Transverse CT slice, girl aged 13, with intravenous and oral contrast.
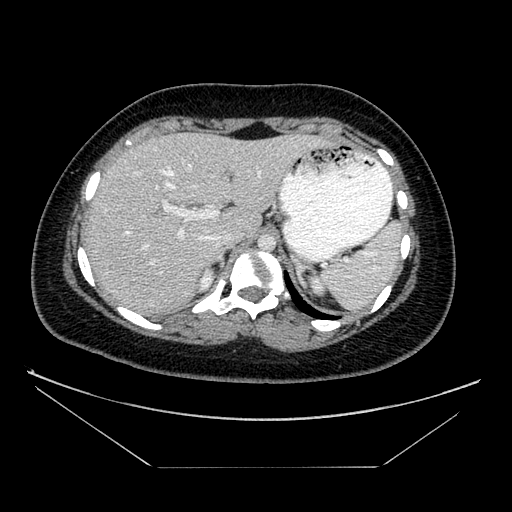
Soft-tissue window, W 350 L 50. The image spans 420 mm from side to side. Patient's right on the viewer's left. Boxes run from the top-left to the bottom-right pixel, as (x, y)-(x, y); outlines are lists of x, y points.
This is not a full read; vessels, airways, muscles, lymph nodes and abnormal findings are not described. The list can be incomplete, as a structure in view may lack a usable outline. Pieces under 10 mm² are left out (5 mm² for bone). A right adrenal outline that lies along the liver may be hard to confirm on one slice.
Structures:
[{"structure": "spinal canal", "location": ["(241, 286)-(262, 301)"]},
{"structure": "left lung", "location": ["outline (289, 282) (305, 303) (318, 312) (324, 314) (326, 317) (315, 317) (301, 310) (292, 298) (292, 295) (288, 288)"], "area": "2.5 cm²"},
{"structure": "liver", "location": ["outline (175, 133) (204, 133) (240, 140) (308, 134) (335, 141) (314, 146) (290, 162) (257, 227) (235, 244) (223, 246) (210, 259) (196, 278) (192, 295) (183, 307) (162, 315) (148, 316) (116, 302) (100, 286) (86, 251) (84, 228) (94, 192) (106, 168) (133, 146)"], "area": "176.2 cm²"},
{"structure": "spleen", "location": ["outline (394, 219) (399, 221) (401, 233) (396, 262) (389, 278) (368, 304) (355, 310) (346, 309) (328, 288) (321, 274) (322, 268) (342, 256) (363, 248)"], "area": "26.4 cm²"},
{"structure": "stomach", "location": ["outline (334, 143) (358, 148) (384, 165) (392, 184) (392, 206) (387, 220) (372, 237) (311, 265) (299, 259) (284, 240) (276, 210) (276, 194) (286, 171) (296, 159) (318, 146)"], "area": "72.2 cm²"},
{"structure": "right adrenal gland", "location": ["outline (226, 246) (227, 249) (223, 256) (223, 267) (220, 268) (217, 262) (208, 267) (209, 264)"], "area": "1.2 cm²"},
{"structure": "left adrenal gland", "location": ["outline (290, 253) (292, 253) (302, 264) (311, 267) (318, 273) (313, 273) (306, 270) (301, 274) (306, 282) (305, 289) (301, 286) (297, 279) (294, 265) (289, 256)"], "area": "2.3 cm²"},
{"structure": "right kidney", "location": ["(197, 270)-(214, 293)"], "area": "1.9 cm²"},
{"structure": "left kidney", "location": ["(310, 276)-(325, 295)"], "area": "1.6 cm²"},
{"structure": "bones", "location": ["outline (80, 248) (83, 249) (88, 259) (94, 281) (93, 285) (84, 277) (80, 268) (78, 262) (78, 250)", "outline (96, 172) (99, 173) (99, 180) (95, 187) (93, 195) (89, 199) (87, 199) (85, 197) (86, 187) (89, 179)", "outline (119, 307) (124, 307) (139, 314) (149, 322) (153, 324) (158, 324) (160, 326) (159, 329) (146, 328) (130, 321) (119, 312)", "outline (259, 252) (267, 252) (273, 256) (281, 269) (283, 290) (276, 296) (278, 302) (274, 307) (258, 312) (254, 318) (240, 307) (233, 307) (220, 314) (210, 309) (202, 312) (194, 312) (192, 310) (197, 303) (216, 289) (221, 279) (224, 281) (224, 284) (220, 291) (219, 299) (221, 300) (229, 296) (232, 289) (230, 276) (236, 260) (242, 254) (247, 254) (253, 269) (252, 273) (261, 283) (258, 286) (254, 284) (240, 288) (236, 293) (245, 300) (255, 304) (259, 303) (273, 289) (269, 285) (273, 281) (273, 274) (259, 256)", "(312, 320)-(339, 331)", "outline (386, 286) (390, 287) (388, 296) (376, 310) (372, 311) (371, 310) (377, 297)", "(378, 149)-(393, 164)", "(397, 191)-(407, 208)", "(400, 235)-(410, 258)"]},
{"structure": "skin surface", "location": ["outline (202, 82) (301, 82) (334, 86) (374, 104) (407, 133) (437, 183) (455, 248) (455, 285) (451, 304) (438, 331) (421, 349) (381, 371) (352, 379) (301, 385) (236, 385) (140, 371) (68, 345) (44, 326) (32, 298) (32, 251) (40, 218) (64, 169) (83, 144) (129, 104) (157, 90)"]}]